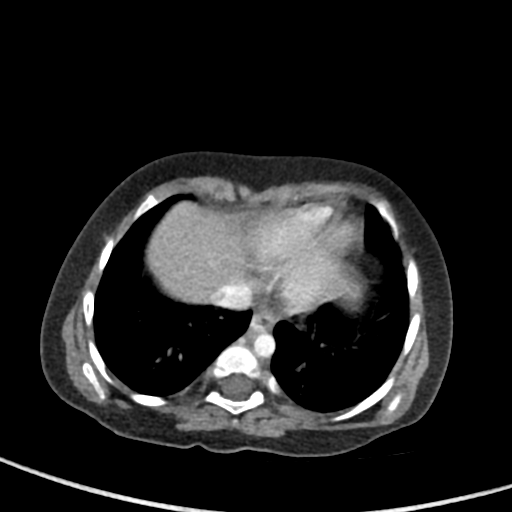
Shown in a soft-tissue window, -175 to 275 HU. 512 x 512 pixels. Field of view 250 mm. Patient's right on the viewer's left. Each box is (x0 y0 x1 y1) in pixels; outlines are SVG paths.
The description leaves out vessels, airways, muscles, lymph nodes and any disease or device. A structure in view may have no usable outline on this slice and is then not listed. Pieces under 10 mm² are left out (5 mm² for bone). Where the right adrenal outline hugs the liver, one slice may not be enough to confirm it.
Pediatric CT, axial slice, 3-year-old boy, contrast given.
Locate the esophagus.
At (251 310 273 332).
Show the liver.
Outline M183 202L216 209L273 210L252 219L243 230L240 259L247 284L226 283L206 302H189L169 293L159 283L148 264V247L167 214Z; (341 278 361 309).
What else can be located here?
Right lung: outline M171 198L176 199L154 221L136 250L139 281L161 300L181 306L196 316L223 320L233 313L249 312L250 317L245 330L186 385L172 393L152 395L132 388L107 365L96 343L94 303L106 265L119 242L142 215Z with a hole M171 345L181 349L184 356L181 362L177 359L176 350L169 357L165 355Z
Vertebral canal: (222 373 252 400)
Heart: outline M308 203L333 206L351 226L353 248L348 260L347 285L334 299L310 309L285 312L252 287L242 262V243L247 227L254 220Z
Left lung: outline M369 206L375 209L389 229L403 270L408 306L403 343L384 380L367 396L341 409H310L291 398L272 372V357L276 350L274 328L279 322H287L300 331H306L331 314L349 326L351 339L356 343L373 332L386 317V313L380 312L381 290L387 282L386 268L365 240V213Z
Bone: (83 292 93 323); outline M85 363H87L91 367L98 386L103 393V397L100 396L94 384L85 375L83 370V366Z; outline M90 342L93 344L99 354L103 362L104 371L110 381L102 375L94 363L90 354Z; (99 240 113 269); (133 395 163 405); (136 195 157 216); outline M212 392H216L222 398L233 402L246 401L250 398L252 394L255 392H259L262 395L263 400L261 403L253 407L237 413H233L224 407L207 400L206 398Z; (214 346 258 376); (268 377 275 391); outline M391 378L393 379V381L390 388L377 401L353 415L341 419H336L339 416L346 414L354 409Z; outline M378 204L383 205L386 212L392 219L395 225V229L389 220L380 212Z; (389 396 399 410); (404 314 419 353); (407 262 417 296)
Body surface (skin): outline M188 151L338 158L374 168L405 191L431 228L443 255L453 313L451 349L445 374L430 406L417 420L363 447L332 456L218 453L147 445L125 439L58 396L42 368L40 333L52 286L69 249L101 202L130 174L159 158Z